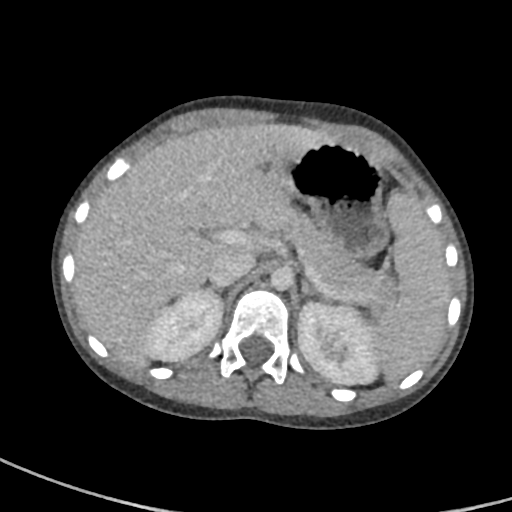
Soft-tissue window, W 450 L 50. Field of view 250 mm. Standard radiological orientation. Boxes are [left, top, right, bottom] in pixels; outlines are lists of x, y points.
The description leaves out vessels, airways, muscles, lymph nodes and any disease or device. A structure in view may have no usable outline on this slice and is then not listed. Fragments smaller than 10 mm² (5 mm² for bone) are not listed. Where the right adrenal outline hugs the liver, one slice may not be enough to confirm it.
Pediatric CT, axial slice, female, 5 years old, with contrast.
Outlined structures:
- Spinal canal: [242, 335, 270, 362]
- Liver: outline 262,124 306,128 332,139 306,147 288,165 285,183 290,209 283,226 267,245 257,251 220,259 202,284 174,296 156,309 148,318 142,334 141,348 148,361 146,365 122,359 90,331 76,303 77,247 93,206 146,153 161,144 196,132
- Spleen: outline 396,189 407,192 417,202 441,237 449,296 443,333 436,350 407,375 387,381 380,368 373,328 399,298 395,262 397,241 387,213 388,197
- Stomach: outline 328,142 362,152 382,172 382,209 389,240 370,255 351,256 339,251 322,231 314,210 290,191 288,169 291,164 307,148
- Pancreas: outline 294,210 302,211 337,252 367,265 377,273 391,276 397,286 394,303 374,316 366,307 340,300 317,272 305,262 303,248 296,243 287,229 286,222
- Left adrenal gland: [302, 285, 325, 298]
- Right kidney: outline 196,290 208,290 221,299 223,315 215,335 189,357 178,360 149,357 144,352 143,343 151,317 157,311 171,306 184,294
- Left kidney: outline 308,302 351,306 368,322 378,363 374,380 363,384 339,383 323,376 307,362 298,343 298,319
- Skeleton: [64, 256, 73, 279]; [76, 203, 88, 221]; [89, 337, 106, 355]; [108, 159, 128, 179]; [151, 368, 170, 378]; outline 255,291 273,294 282,302 287,312 287,346 289,353 297,358 301,369 297,370 288,363 281,382 277,382 263,368 273,354 274,346 260,329 254,330 240,340 238,349 244,362 229,375 225,376 221,370 223,354 220,352 212,355 214,347 228,333 239,301 245,295; [333, 390, 354, 401]; [401, 371, 421, 387]; [428, 205, 441, 222]; [446, 246, 457, 265]; [448, 299, 459, 323]
- Outer skin contour: outline 223,95 327,102 369,114 392,128 409,144 451,204 471,256 471,318 461,348 445,375 408,409 375,423 342,429 301,429 248,419 181,417 148,407 110,386 89,368 70,341 54,297 51,261 58,222 74,190 106,153 152,118 191,100